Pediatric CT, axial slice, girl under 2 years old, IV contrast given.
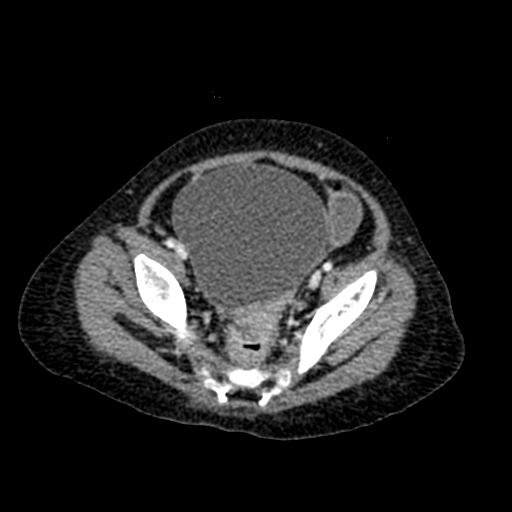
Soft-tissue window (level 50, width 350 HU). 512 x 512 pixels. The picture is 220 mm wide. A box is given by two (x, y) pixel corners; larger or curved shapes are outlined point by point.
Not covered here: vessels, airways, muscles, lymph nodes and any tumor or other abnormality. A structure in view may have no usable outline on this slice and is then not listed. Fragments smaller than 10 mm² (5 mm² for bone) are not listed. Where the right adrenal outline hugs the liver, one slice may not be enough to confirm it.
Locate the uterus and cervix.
Outline (288, 292) (291, 292) (290, 297) (286, 304) (283, 306) (242, 313) (237, 312) (242, 309) (253, 308) (267, 304) (278, 299).
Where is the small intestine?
Outline (340, 180) (345, 182) (359, 198) (362, 206) (362, 220) (358, 229) (348, 242) (332, 247) (330, 245) (331, 224) (328, 195) (322, 183) (325, 181); 3.4 cm².
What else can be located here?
Urinary bladder: outline (250, 162) (283, 170) (311, 187) (323, 204) (328, 238) (318, 260) (294, 287) (277, 297) (242, 305) (225, 305) (202, 291) (173, 230) (172, 210) (177, 193) (191, 181) (221, 167); 31.5 cm²
Large intestine: outline (219, 305) (234, 310) (237, 316) (283, 310) (278, 318) (275, 337) (273, 340) (269, 341) (265, 337) (254, 338) (246, 336) (243, 333) (236, 319) (221, 317) (218, 314) (217, 307); 2.2 cm²
Rectum: outline (230, 323) (236, 326) (239, 330) (241, 337) (244, 340) (250, 342) (263, 340) (268, 344) (270, 347) (269, 355) (260, 365) (246, 367) (238, 365) (231, 360) (224, 338) (224, 330) (226, 326); 2.3 cm²
Bones: outline (140, 254) (163, 266) (174, 277) (180, 287) (186, 308) (184, 328) (187, 334) (184, 337) (180, 337) (175, 327) (156, 315) (143, 301) (137, 284) (134, 261); (205, 379)-(230, 402); (229, 369)-(263, 386); (260, 388)-(279, 405); outline (372, 270) (375, 272) (376, 279) (366, 306) (329, 343) (319, 358) (300, 373) (298, 369) (302, 338) (317, 310) (365, 273)
Skin surface: outline (248, 117) (298, 120) (343, 136) (382, 169) (407, 206) (447, 286) (464, 341) (463, 358) (454, 375) (411, 407) (342, 433) (296, 440) (267, 439) (147, 415) (49, 371) (25, 346) (18, 328) (20, 301) (31, 275) (52, 248) (169, 145) (204, 126)